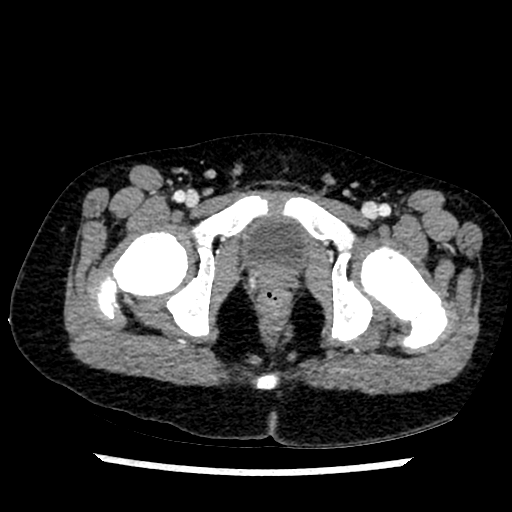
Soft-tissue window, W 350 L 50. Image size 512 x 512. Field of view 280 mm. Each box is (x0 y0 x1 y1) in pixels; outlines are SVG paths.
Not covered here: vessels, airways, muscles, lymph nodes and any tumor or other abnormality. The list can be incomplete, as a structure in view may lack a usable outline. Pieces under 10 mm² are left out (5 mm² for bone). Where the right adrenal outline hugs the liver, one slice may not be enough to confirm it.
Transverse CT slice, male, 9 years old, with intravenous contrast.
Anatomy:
Right proximal femur: outline M150 232H165L179 242L187 257L185 273L180 282L166 293L137 295L120 290L113 304V317L110 319L98 306V289L105 276L130 245L140 236Z. Urinary bladder: outline M267 216L291 217L305 231L308 238V251L305 265L300 272H292L284 267L251 266L244 263L242 258L244 234L252 224Z. Rectum at (256 288 293 309). The prostate is at (259 269 285 287). The left proximal femur is at outline M384 245L403 255L443 303L447 317L445 329L429 344L416 348L403 346L402 338L410 334L412 323L394 313L362 285L363 261L371 252Z. The other bones are at outline M247 196H258L265 200L267 211L253 217L235 234L226 236L218 233L212 238L209 249L214 260V276L208 305V332L205 335H191L176 323L167 307V302L198 275L201 262L198 248L201 245L193 230L214 214Z; (258 376 275 387); outline M298 197L315 203L342 222L353 237L351 246L341 250L330 238L323 240L318 239L314 237L297 218L285 214L284 207L286 202L291 198Z; (331 252 372 341). Outer skin contour: outline M252 133L288 134L318 140L449 182L484 200L510 228V298L497 338L470 394L446 422L398 439L335 449H297L270 441L205 439L168 425L94 405L45 377L21 352L10 324L12 288L46 214L76 177L117 157Z.